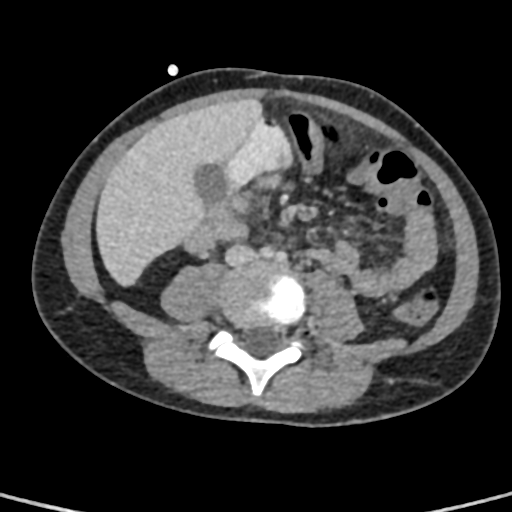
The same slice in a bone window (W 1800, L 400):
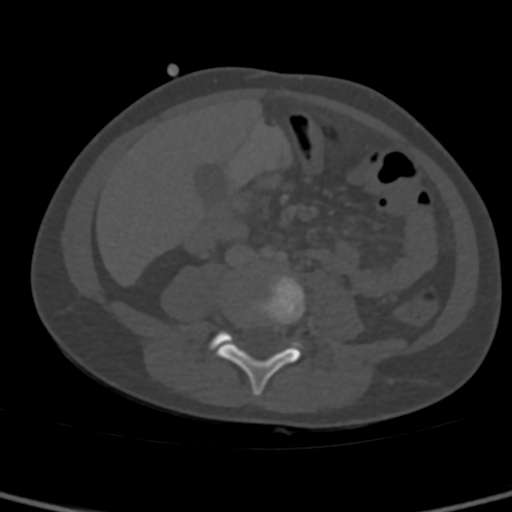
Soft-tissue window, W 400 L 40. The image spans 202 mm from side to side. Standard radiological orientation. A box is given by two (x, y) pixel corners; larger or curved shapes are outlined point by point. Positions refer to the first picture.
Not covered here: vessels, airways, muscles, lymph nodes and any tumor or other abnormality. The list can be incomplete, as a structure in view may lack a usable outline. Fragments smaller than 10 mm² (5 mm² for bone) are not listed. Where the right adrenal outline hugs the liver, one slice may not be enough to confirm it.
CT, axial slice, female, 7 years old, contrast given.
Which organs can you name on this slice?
Liver, small intestine, gallbladder and large intestine.
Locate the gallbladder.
Outline (206, 161) (214, 161) (220, 163) (225, 168) (228, 178) (228, 193) (225, 200) (217, 205) (212, 206) (205, 205) (199, 200) (194, 191) (191, 180) (194, 168) (198, 164).
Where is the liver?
Outline (242, 99) (258, 100) (262, 105) (260, 114) (243, 139) (225, 159) (199, 161) (189, 172) (191, 189) (204, 210) (201, 220) (184, 238) (154, 256) (133, 282) (127, 285) (118, 283) (104, 262) (97, 237) (100, 198) (115, 167) (141, 137) (166, 120) (206, 106).
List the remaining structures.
- Small intestine: outline (263, 115) (274, 119) (282, 128) (293, 153) (293, 162) (283, 170) (281, 180) (275, 187) (248, 186) (254, 195) (253, 206) (240, 218) (248, 229) (246, 239) (219, 239) (210, 250) (200, 253) (186, 251) (183, 248) (185, 240) (201, 223) (207, 211) (227, 201) (230, 179) (225, 161); (282, 179)-(294, 190); outline (422, 213) (429, 213) (433, 217) (437, 257) (430, 269) (404, 289) (393, 290) (377, 297) (367, 296) (360, 293) (347, 276) (331, 273) (317, 259) (294, 257) (292, 254) (296, 250) (319, 247) (335, 251) (337, 241) (345, 240) (357, 251) (358, 263) (362, 269) (390, 266) (404, 256) (406, 217)
- Large intestine: outline (293, 110) (305, 112) (317, 122) (332, 122) (338, 125) (345, 133) (346, 146) (343, 151) (337, 152) (329, 148) (323, 150) (324, 165) (322, 171) (318, 174) (308, 176) (302, 173) (300, 158) (287, 123) (287, 114); outline (373, 147) (398, 149) (413, 159) (420, 183) (433, 197) (432, 209) (407, 214) (381, 211) (372, 195) (363, 192) (360, 185) (350, 183) (346, 179) (347, 171); outline (425, 286) (433, 286) (437, 290) (439, 295) (439, 303) (434, 315) (424, 323) (418, 325) (408, 325) (398, 320) (393, 314) (394, 309) (410, 300) (421, 288); (445, 225)-(452, 248)
- Bones: outline (221, 331) (228, 333) (232, 337) (231, 341) (255, 360) (264, 361) (274, 354) (290, 347) (293, 342) (299, 344) (297, 347) (300, 351) (300, 355) (295, 361) (286, 363) (275, 371) (267, 379) (261, 392) (256, 395) (253, 393) (252, 385) (247, 373) (233, 361) (217, 355) (216, 348) (210, 348) (210, 343); outline (283, 276) (292, 278) (299, 285) (303, 293) (303, 311) (296, 319) (286, 323) (283, 323) (274, 317) (271, 317) (268, 312) (263, 311) (260, 306) (260, 304) (267, 302) (273, 295) (272, 286)
- Skin surface: outline (210, 68) (253, 68) (311, 74) (359, 84) (402, 108) (457, 163) (479, 195) (491, 221) (499, 256) (501, 297) (489, 348) (477, 368) (456, 389) (414, 411) (355, 427) (314, 429) (222, 421) (186, 415) (137, 399) (87, 373) (58, 346) (38, 312) (32, 291) (34, 246) (56, 189) (88, 143) (131, 104) (158, 86)